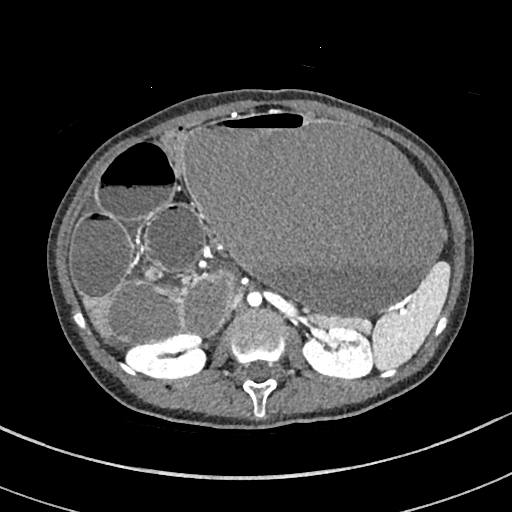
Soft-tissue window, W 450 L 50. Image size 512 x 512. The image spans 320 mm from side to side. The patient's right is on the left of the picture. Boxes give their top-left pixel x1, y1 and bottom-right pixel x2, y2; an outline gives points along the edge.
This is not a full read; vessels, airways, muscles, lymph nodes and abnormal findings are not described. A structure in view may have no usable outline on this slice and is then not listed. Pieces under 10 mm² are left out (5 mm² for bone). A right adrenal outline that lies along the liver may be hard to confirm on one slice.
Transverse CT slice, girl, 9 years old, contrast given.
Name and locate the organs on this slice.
The small intestine is at outline [143, 140, 156, 143, 165, 154, 176, 177, 173, 198, 187, 203, 198, 216, 204, 231, 204, 246, 199, 260, 191, 269, 168, 271, 158, 266, 146, 252, 147, 221, 140, 219, 121, 223, 133, 247, 125, 279, 155, 282, 172, 290, 179, 304, 182, 329, 161, 341, 144, 341, 115, 348, 104, 343, 96, 333, 76, 289, 68, 254, 81, 216, 98, 209, 95, 184, 99, 174, 118, 153]. Right kidney: outline [186, 334, 194, 335, 201, 339, 198, 345, 205, 354, 204, 366, 196, 374, 173, 378, 150, 376, 133, 369, 126, 362, 127, 353, 135, 346, 156, 344, 174, 336]. Large intestine: outline [186, 124, 192, 125, 182, 141, 180, 156, 181, 175, 179, 175, 172, 165, 170, 158, 160, 140, 160, 137, 166, 131]. Duodenum: x1=182 y1=273 x2=233 y2=334; x1=206 y1=112 x2=305 y2=129. The stomach is at outline [315, 119, 352, 124, 389, 142, 431, 188, 440, 205, 443, 238, 435, 261, 409, 293, 366, 316, 316, 311, 253, 276, 223, 243, 184, 175, 184, 142, 195, 129, 296, 131]. Spinal canal: x1=248 y1=360 x2=269 y2=381. Pancreas at x1=267 y1=288 x2=277 y2=293; x1=288 y1=299 x2=297 y2=305; x1=302 y1=307 x2=309 y2=313; outline [310, 314, 328, 317, 364, 319, 370, 322, 371, 330, 370, 333, 366, 335, 361, 331, 350, 327, 320, 326, 311, 322, 308, 319, 308, 316]. Left kidney at x1=302 y1=328 x2=372 y2=378. Spleen: outline [438, 262, 448, 264, 449, 281, 444, 304, 435, 322, 409, 359, 392, 369, 384, 371, 378, 369, 374, 361, 372, 345, 372, 333, 377, 322, 394, 310, 404, 315, 411, 297]. The bones are at x1=74 y1=313 x2=84 y2=327; x1=121 y1=364 x2=134 y2=374; outline [280, 338, 282, 338, 283, 340, 283, 349, 278, 358, 270, 363, 269, 361, 263, 359, 241, 362, 232, 349, 233, 345, 238, 349, 241, 354, 244, 354, 252, 348, 255, 350, 262, 347, 270, 352, 278, 347, 280, 343]; outline [269, 379, 275, 380, 276, 386, 266, 396, 265, 403, 263, 405, 264, 413, 262, 416, 259, 416, 256, 415, 254, 412, 253, 400, 251, 396, 243, 388, 243, 384, 246, 380, 251, 380, 257, 384, 263, 383]; x1=382 y1=370 x2=395 y2=377; x1=436 y1=318 x2=445 y2=334. Skin surface at outline [249, 88, 310, 90, 394, 120, 417, 135, 438, 155, 454, 177, 465, 201, 473, 235, 473, 271, 467, 308, 457, 335, 439, 364, 422, 382, 365, 413, 332, 421, 262, 430, 196, 427, 150, 417, 123, 405, 93, 377, 71, 347, 60, 325, 48, 279, 48, 236, 56, 211, 83, 165, 113, 136, 160, 110, 203, 94].